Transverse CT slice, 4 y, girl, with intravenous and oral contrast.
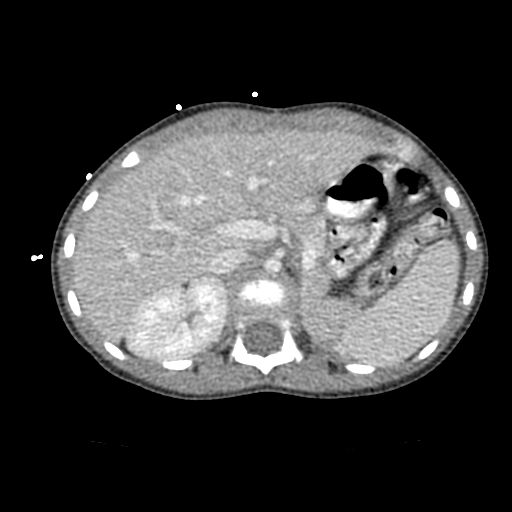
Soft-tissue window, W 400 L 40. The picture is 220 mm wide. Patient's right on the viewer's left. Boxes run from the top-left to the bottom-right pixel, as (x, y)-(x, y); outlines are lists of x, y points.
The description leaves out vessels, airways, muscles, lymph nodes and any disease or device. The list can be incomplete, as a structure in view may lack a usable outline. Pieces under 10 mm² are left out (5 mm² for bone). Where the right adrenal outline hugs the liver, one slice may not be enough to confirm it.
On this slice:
- Spinal canal: (243, 323)-(281, 354)
- Liver: outline (270, 129) (346, 132) (376, 140) (384, 149) (354, 161) (322, 183) (277, 237) (236, 266) (169, 282) (147, 292) (129, 311) (120, 342) (110, 342) (86, 312) (76, 289) (72, 267) (80, 232) (96, 204) (126, 174) (167, 142) (205, 133)
- Spleen: outline (442, 240) (456, 243) (460, 259) (453, 303) (441, 327) (416, 352) (396, 363) (370, 365) (342, 357) (338, 352) (338, 340) (344, 329) (395, 286) (426, 247)
- Stomach: outline (366, 159) (379, 165) (388, 175) (392, 190) (391, 205) (383, 211) (352, 221) (340, 222) (325, 216) (321, 209) (321, 198) (326, 186) (341, 173)
- Pancreas: outline (316, 212) (322, 216) (325, 230) (323, 269) (330, 278) (325, 296) (351, 300) (362, 308) (326, 350) (313, 343) (301, 316) (302, 277) (315, 266) (316, 253) (299, 241) (291, 229) (297, 219)
- Small intestine: outline (379, 215) (384, 215) (386, 221) (375, 248) (351, 271) (341, 277) (333, 278) (328, 273) (325, 263) (327, 231) (330, 224) (354, 224)
- Large intestine: outline (435, 202) (441, 202) (451, 217) (449, 231) (424, 246) (402, 275) (387, 289) (373, 297) (358, 295) (354, 283) (359, 272) (404, 227); (391, 163)-(434, 206)
- Right kidney: outline (207, 277) (220, 280) (226, 290) (227, 315) (219, 335) (203, 349) (178, 359) (144, 359) (133, 353) (126, 332) (135, 307) (162, 287) (179, 284) (185, 290) (194, 281)
- Bones: (64, 234)-(74, 257); (68, 291)-(80, 315); (82, 191)-(97, 210); (104, 342)-(124, 359); (122, 151)-(139, 167); (163, 359)-(191, 370); outline (287, 330) (293, 340) (296, 349) (301, 355) (301, 359) (298, 361) (294, 358) (288, 362) (274, 365) (267, 373) (264, 373) (254, 365) (245, 364) (237, 361) (232, 355) (234, 345) (238, 337) (240, 338) (246, 352) (249, 354) (256, 354) (262, 357) (266, 357) (270, 354) (276, 353) (281, 350) (284, 341) (284, 335); (240, 280)-(283, 305); (347, 364)-(373, 373); (419, 341)-(437, 358); (445, 187)-(459, 207); (463, 282)-(473, 304); (466, 231)-(476, 249)
- Skin surface: outline (220, 101) (269, 106) (337, 101) (365, 106) (407, 128) (452, 172) (471, 199) (481, 221) (487, 243) (488, 267) (483, 296) (472, 322) (436, 367) (406, 385) (372, 395) (313, 398) (254, 393) (196, 400) (159, 394) (125, 381) (100, 365) (78, 343) (58, 309) (50, 271) (54, 237) (68, 204) (88, 176) (138, 133) (181, 108)